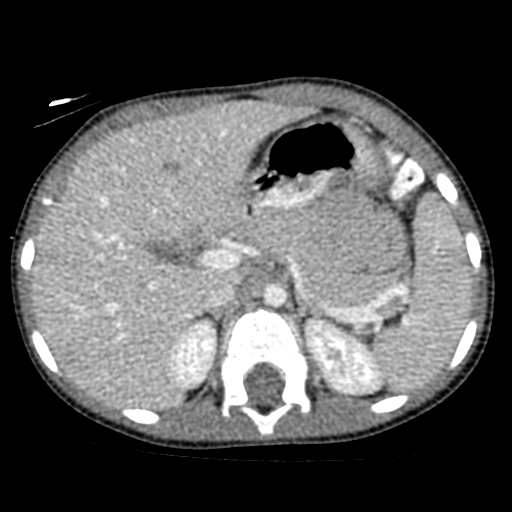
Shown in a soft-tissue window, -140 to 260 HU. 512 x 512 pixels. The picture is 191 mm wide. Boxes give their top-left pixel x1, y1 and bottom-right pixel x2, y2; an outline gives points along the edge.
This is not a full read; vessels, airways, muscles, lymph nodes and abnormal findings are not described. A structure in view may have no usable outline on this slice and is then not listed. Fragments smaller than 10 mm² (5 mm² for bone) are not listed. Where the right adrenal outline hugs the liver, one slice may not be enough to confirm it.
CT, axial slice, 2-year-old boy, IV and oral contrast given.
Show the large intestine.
Outline [383, 136, 412, 158, 425, 174, 422, 184, 406, 207, 401, 211, 395, 208, 386, 193, 390, 181, 390, 168, 384, 151, 378, 141, 379, 138]; 2.6 cm².
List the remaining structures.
Liver: outline [242, 99, 313, 106, 320, 111, 270, 132, 257, 144, 243, 172, 233, 223, 228, 229, 197, 247, 186, 247, 164, 237, 146, 237, 140, 244, 144, 255, 182, 270, 236, 270, 241, 276, 236, 294, 193, 319, 172, 341, 164, 370, 170, 383, 186, 392, 178, 406, 157, 410, 117, 407, 96, 401, 64, 374, 36, 321, 32, 275, 40, 225, 62, 190, 75, 160, 98, 140, 145, 120]; 65.2 cm²
Gallbladder: x1=142 y1=239 x2=195 y2=267; 1.4 cm²
Right kidney: outline [201, 319, 208, 319, 215, 327, 217, 336, 215, 356, 202, 382, 194, 388, 183, 389, 177, 386, 168, 375, 168, 356, 177, 338, 188, 327]; 3.6 cm²
Pancreas: outline [250, 223, 277, 226, 302, 236, 319, 247, 344, 272, 381, 275, 399, 270, 410, 263, 411, 274, 408, 279, 365, 305, 325, 305, 314, 298, 304, 276, 287, 253, 281, 260, 273, 260, 267, 258, 255, 245, 230, 239, 232, 229]; 7.6 cm²
Duodenum: x1=238 y1=198 x2=262 y2=222
Stomach: outline [326, 114, 342, 116, 374, 140, 387, 167, 385, 183, 371, 191, 334, 186, 294, 207, 264, 207, 248, 199, 242, 190, 244, 181, 250, 170, 262, 162, 273, 137, 289, 126]; 12.8 cm²
Spinal canal: x1=243 y1=361 x2=285 y2=405
Small intestine: outline [334, 188, 378, 194, 393, 208, 403, 221, 410, 245, 409, 258, 403, 265, 378, 273, 344, 269, 320, 244, 305, 234, 262, 220, 269, 208, 296, 209]; 10.6 cm²
Left adrenal gland: x1=294 y1=290 x2=309 y2=318
Left kidney: outline [310, 317, 320, 318, 339, 326, 363, 341, 377, 360, 384, 379, 382, 387, 372, 393, 358, 396, 341, 393, 331, 388, 310, 357, 304, 342, 304, 323]; 5.8 cm²
Spleen: outline [428, 191, 434, 191, 444, 199, 461, 234, 471, 276, 471, 308, 463, 332, 442, 368, 413, 390, 394, 391, 386, 382, 372, 343, 412, 298, 415, 261, 413, 217, 419, 199]; 15.8 cm²
Bones: x1=21 y1=239 x2=34 y2=269; x1=32 y1=331 x2=57 y2=371; x1=123 y1=409 x2=158 y2=423; outline [260, 309, 277, 314, 291, 326, 307, 367, 304, 393, 309, 409, 303, 412, 298, 403, 292, 403, 273, 424, 270, 433, 262, 433, 242, 409, 249, 408, 267, 416, 286, 404, 282, 398, 285, 374, 269, 361, 256, 362, 244, 374, 242, 382, 246, 402, 229, 405, 228, 414, 223, 414, 225, 387, 222, 364, 228, 355, 231, 332, 242, 316]; x1=372 y1=395 x2=407 y2=412; x1=436 y1=174 x2=457 y2=204; x1=451 y1=321 x2=476 y2=367; x1=465 y1=233 x2=480 y2=268
Skin surface: outline [287, 76, 336, 78, 381, 94, 417, 121, 452, 160, 477, 204, 493, 260, 493, 314, 489, 336, 478, 362, 466, 379, 430, 410, 387, 431, 344, 443, 191, 451, 136, 441, 95, 423, 69, 406, 47, 385, 34, 367, 18, 328, 10, 282, 11, 248, 19, 215, 32, 185, 77, 127, 104, 106, 165, 90]